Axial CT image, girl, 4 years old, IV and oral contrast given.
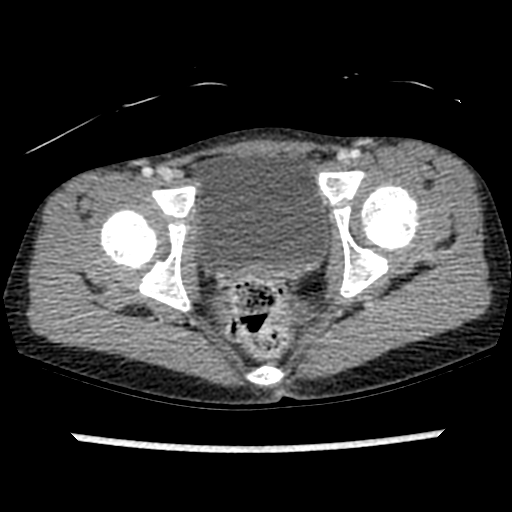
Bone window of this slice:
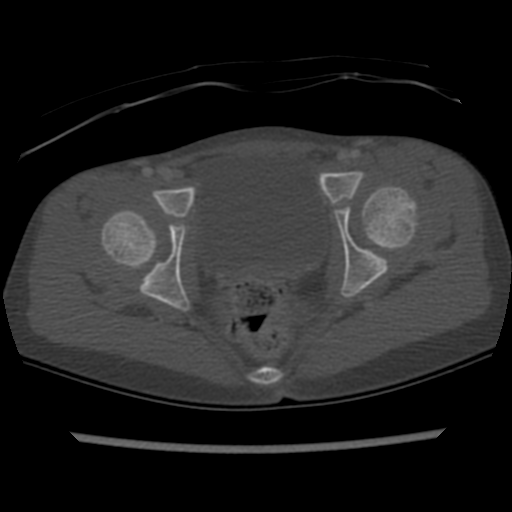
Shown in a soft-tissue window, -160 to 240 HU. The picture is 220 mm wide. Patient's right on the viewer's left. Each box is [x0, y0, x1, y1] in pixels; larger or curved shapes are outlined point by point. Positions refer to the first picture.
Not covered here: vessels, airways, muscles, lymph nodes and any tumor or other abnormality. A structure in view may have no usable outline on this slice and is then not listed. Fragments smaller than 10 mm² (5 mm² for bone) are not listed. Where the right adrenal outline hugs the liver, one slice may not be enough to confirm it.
Outlined structures:
Urinary bladder: outline 272,156 294,158 310,167 324,219 321,248 308,264 282,265 259,261 219,271 204,260 197,174 220,162; 23.1 cm²
Rectum: outline 257,266 287,268 298,287 298,318 293,338 282,356 270,360 253,358 241,350 215,322 208,306 208,289 215,276; 12.6 cm²
Right femoral head: outline 122,211 131,211 138,214 154,233 155,243 151,255 144,262 137,265 124,265 115,261 107,253 102,244 102,230 105,223 113,215; 4.2 cm²
Left proximal femur: outline 387,186 404,188 413,195 417,203 417,225 411,240 403,246 387,246 372,242 366,235 362,225 361,213 366,199 375,190; 5.3 cm²
Other bones: outline 170,224 183,224 186,227 179,263 181,283 189,301 189,308 185,311 145,295 139,289 144,276 157,262 164,262 171,253 172,244 168,228; outline 187,186 192,186 195,189 195,192 193,203 183,217 176,217 173,215 166,214 152,195 153,191 155,190 167,190; [248, 366, 282, 384]; outline 352,171 360,171 363,173 363,176 360,180 355,193 350,199 344,197 336,203 332,204 329,198 320,187 319,175 322,172; outline 346,206 350,208 347,230 354,243 360,248 371,250 384,258 387,261 388,267 384,273 370,284 349,297 341,293 344,280 345,257 340,231 334,214 335,209 342,209
Skin surface: outline 258,127 285,127 341,136 414,138 446,148 467,161 486,183 510,236 511,272 507,299 510,303 492,343 469,358 386,387 326,399 259,405 196,403 141,393 43,363 20,348 4,309 1,292 32,216 55,188 73,176 99,166 166,152 227,132